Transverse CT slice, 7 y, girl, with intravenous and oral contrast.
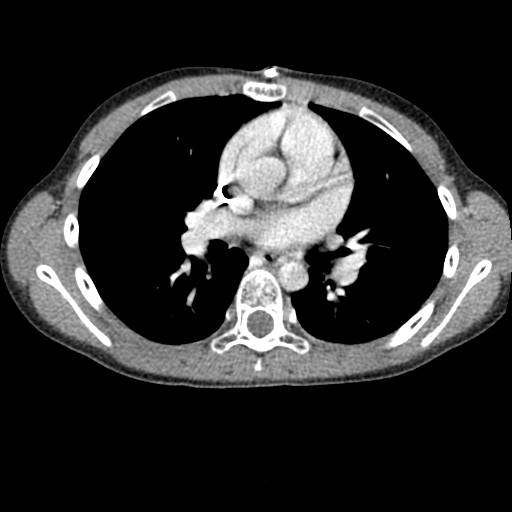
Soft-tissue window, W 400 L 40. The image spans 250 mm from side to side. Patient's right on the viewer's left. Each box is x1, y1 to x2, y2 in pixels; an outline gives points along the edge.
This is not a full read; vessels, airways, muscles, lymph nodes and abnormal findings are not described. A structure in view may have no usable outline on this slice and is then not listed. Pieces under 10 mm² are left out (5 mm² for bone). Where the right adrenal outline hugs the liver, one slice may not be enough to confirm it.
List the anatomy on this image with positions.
- Vertebral canal: outline [256, 311, 263, 311, 267, 313, 272, 319, 271, 328, 264, 335, 253, 334, 248, 326, 247, 320, 249, 315]
- Right lung: outline [230, 94, 242, 94, 276, 105, 244, 123, 226, 142, 219, 157, 213, 193, 185, 215, 186, 230, 181, 235, 181, 245, 188, 255, 200, 258, 210, 241, 219, 239, 230, 247, 241, 248, 248, 257, 248, 263, 217, 330, 190, 343, 158, 343, 124, 324, 105, 304, 89, 275, 78, 242, 80, 193, 101, 158, 140, 117, 184, 98]
- Left lung: outline [312, 105, 357, 116, 398, 142, 428, 177, 447, 218, 447, 250, 435, 287, 418, 309, 396, 329, 365, 342, 344, 343, 316, 337, 302, 326, 292, 304, 292, 295, 309, 281, 310, 266, 306, 256, 310, 251, 334, 253, 341, 248, 347, 250, 344, 255, 331, 260, 324, 275, 328, 282, 325, 285, 326, 299, 337, 302, 346, 294, 346, 287, 357, 279, 367, 261, 370, 245, 364, 241, 369, 232, 367, 228, 347, 238, 338, 232, 356, 181, 340, 138, 329, 123, 312, 109]
- Heart: outline [288, 105, 300, 105, 311, 110, 333, 130, 351, 168, 351, 196, 334, 230, 311, 245, 289, 251, 236, 245, 223, 234, 215, 210, 214, 190, 220, 156, 229, 139, 246, 122]
- Esophagus: outline [254, 249, 271, 250, 276, 255, 275, 264, 272, 267, 256, 266, 251, 264, 249, 260, 249, 255]
- Bone: outline [40, 265, 49, 266, 54, 271, 64, 289, 73, 299, 84, 315, 100, 332, 107, 337, 110, 342, 109, 345, 103, 343, 86, 326, 80, 319, 71, 304, 56, 288, 39, 278, 36, 273, 36, 268]; x1=63 y1=215 x2=78 y2=245; outline [79, 268, 81, 268, 90, 278, 95, 287, 100, 299, 100, 301, 97, 303, 97, 307, 94, 307, 84, 297, 77, 284, 75, 273, 76, 270]; x1=76 y1=156 x2=98 y2=186; x1=144 y1=92 x2=174 y2=112; outline [252, 271, 257, 273, 264, 271, 279, 280, 283, 327, 289, 336, 292, 336, 293, 333, 303, 336, 308, 344, 305, 352, 301, 353, 283, 345, 257, 350, 243, 343, 237, 343, 226, 352, 215, 347, 217, 341, 232, 330, 238, 321, 236, 295, 243, 279] with a hole [262, 309, 272, 316, 274, 328, 264, 337, 256, 338, 248, 331, 246, 319, 253, 311]; outline [247, 82, 257, 82, 270, 85, 274, 84, 277, 86, 284, 86, 285, 93, 283, 96, 272, 100, 255, 99, 244, 92, 244, 85]; outline [366, 109, 376, 112, 381, 119, 392, 126, 405, 139, 410, 147, 406, 147, 381, 127, 369, 120, 366, 116, 362, 115, 361, 114]; outline [428, 304, 432, 305, 432, 311, 429, 317, 417, 331, 404, 342, 395, 346, 390, 345, 390, 343, 400, 328]; outline [483, 259, 487, 259, 491, 263, 491, 267, 487, 275, 476, 282, 467, 291, 450, 318, 433, 339, 427, 345, 422, 345, 422, 340, 443, 321, 465, 287, 473, 269]; x1=438 y1=186 x2=456 y2=218; x1=444 y1=246 x2=458 y2=276
- Body surface (skin): outline [190, 66, 285, 67, 346, 76, 386, 88, 424, 111, 462, 159, 498, 193, 510, 211, 510, 301, 500, 317, 473, 339, 400, 375, 330, 385, 246, 388, 200, 388, 141, 381, 112, 371, 37, 330, 1, 284, 1, 227, 25, 194, 53, 167, 83, 122, 102, 102, 139, 80]